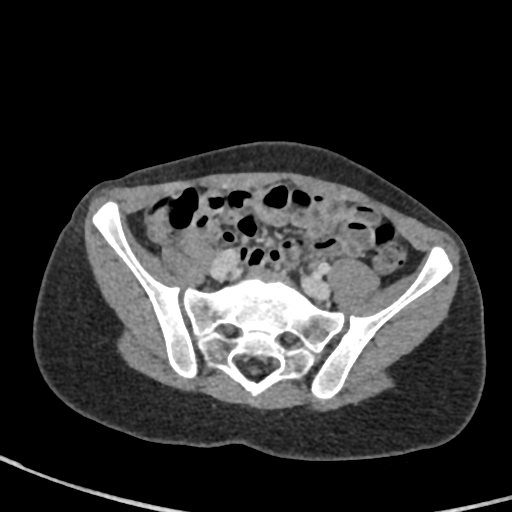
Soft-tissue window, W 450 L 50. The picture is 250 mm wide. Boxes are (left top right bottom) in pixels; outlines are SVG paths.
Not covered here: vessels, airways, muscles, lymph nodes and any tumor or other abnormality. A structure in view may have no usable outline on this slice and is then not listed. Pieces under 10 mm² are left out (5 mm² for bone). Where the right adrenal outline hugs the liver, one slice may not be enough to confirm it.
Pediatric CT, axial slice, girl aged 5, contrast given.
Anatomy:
Small intestine: outline M273 184L302 188L314 194L375 208L380 220L371 229L370 246L359 256L321 255L307 248L295 267H289L283 261H267L259 267L246 266L238 259L241 246L275 248L279 241L300 237L304 231L290 223L278 226L261 223L254 237H246L225 223L220 215L204 211L202 195L209 189L258 190Z; (210 226 237 244)
Large intestine: outline M188 186L194 187L199 192L200 209L211 220L209 235L163 244L153 241L145 224L147 208L161 196Z; (372 222 406 273)
Bones: outline M108 202L117 205L125 240L143 269L161 284L179 288L177 301L195 360L196 371L192 377L180 375L171 365L162 328L147 292L92 220L98 210Z; outline M251 279L264 283L281 282L318 309L343 315L340 330L318 352L307 347L299 336L289 330L279 333L274 341L285 353L307 350L313 361L299 376L279 379L255 395L208 360L198 344L199 338L184 305V295L189 288L213 293Z with a hole M221 322L240 327L243 335L233 341L225 339L215 327Z with a hole M252 352L273 355L280 361V367L257 384L248 381L231 362L236 353Z; outline M435 247H440L445 252L451 264V270L376 330L355 359L341 387L331 397L316 396L312 391V384L326 360L348 331L350 316L367 317L395 302L416 280Z
Skin surface: outline M269 140L319 146L361 164L435 213L454 230L465 246L481 292L486 370L481 397L472 417L457 435L445 443L393 457L333 462L282 458L239 445L191 447L159 444L126 435L84 417L65 404L44 380L32 340L36 300L56 240L82 198L95 186L142 168L236 144Z